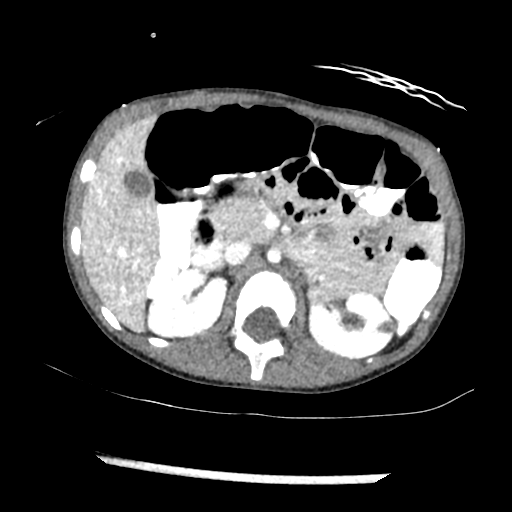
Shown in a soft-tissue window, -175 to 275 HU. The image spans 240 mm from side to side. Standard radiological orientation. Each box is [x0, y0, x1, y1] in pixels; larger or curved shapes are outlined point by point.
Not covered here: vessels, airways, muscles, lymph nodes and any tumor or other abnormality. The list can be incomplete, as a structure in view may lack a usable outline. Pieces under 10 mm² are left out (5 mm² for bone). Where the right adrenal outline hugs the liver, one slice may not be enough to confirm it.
Axial CT image, male aged 3, IV contrast given.
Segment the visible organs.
- Spinal canal: [243, 308, 281, 344]
- Liver: outline 152,114 155,116 142,141 145,167 125,168 120,175 121,187 129,196 152,201 159,224 157,257 145,293 146,330 138,333 125,326 101,301 86,275 81,247 81,218 84,199 105,145 128,124
- Gallbladder: [122, 170, 152, 199]
- Pancreas: [213, 197, 275, 243]
- Duodenum: outline 226,179 237,180 240,188 235,194 221,201 211,212 212,219 223,238 225,264 221,271 207,273 190,264 191,228 212,186
- Small intestine: outline 299,158 308,158 324,170 353,196 360,209 375,217 385,216 395,202 427,174 443,211 443,263 435,262 420,244 411,242 394,265 381,298 359,289 341,301 309,299 305,275 283,254 280,236 291,232 291,224 282,219 264,198 240,193 242,179 263,176
- Large intestine: outline 226,102 279,104 321,124 335,124 387,136 419,164 422,173 383,215 365,211 351,192 308,155 290,159 278,168 254,177 221,178 209,187 191,223 189,265 171,274 149,299 147,291 160,253 161,229 153,199 154,182 143,156 144,140 157,116 166,110 207,108; outline 412,244 421,247 429,258 441,268 442,276 437,292 425,305 411,330 396,343 394,336 397,323 384,306 383,300 395,267 403,252
- Right kidney: outline 192,268 197,269 201,274 201,282 192,294 194,296 212,278 221,278 225,282 223,305 217,319 205,330 187,337 167,337 153,332 147,325 153,298 174,274
- Left kidney: outline 355,292 366,292 375,297 393,319 395,331 386,345 378,351 360,358 347,358 328,351 314,339 309,328 310,305 313,300 321,301 342,327 349,331 358,331 364,326 365,321 362,316 349,311 345,304 347,297
- Skeleton: [70, 226, 80, 254]; [80, 159, 96, 182]; [104, 310, 117, 327]; [149, 338, 168, 347]; outline 261,271 279,274 288,283 295,298 295,311 286,326 281,324 275,311 269,306 257,307 244,319 241,330 256,343 261,344 277,339 283,348 281,355 271,357 266,361 261,378 254,380 250,376 250,360 235,346 236,336 232,330 235,322 236,301 240,291 254,274
- Outer skin contour: outline 203,88 253,90 361,111 411,129 437,148 447,165 461,208 463,263 456,289 439,325 411,358 373,379 324,393 231,388 198,383 162,371 121,348 96,324 74,288 63,249 64,207 74,166 92,132 116,108 147,96